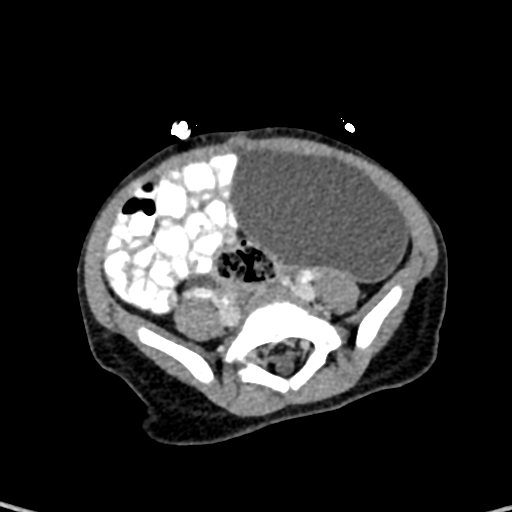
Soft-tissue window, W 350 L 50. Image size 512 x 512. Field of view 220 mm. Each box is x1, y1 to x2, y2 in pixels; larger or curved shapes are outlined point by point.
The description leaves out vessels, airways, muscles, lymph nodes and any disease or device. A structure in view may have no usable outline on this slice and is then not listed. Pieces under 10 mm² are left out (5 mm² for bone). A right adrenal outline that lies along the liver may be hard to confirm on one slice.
Axial CT image, 2 y, girl, contrast given.
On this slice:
Small intestine: outline [227, 151, 236, 153, 227, 185, 235, 231, 211, 254, 210, 270, 188, 277, 175, 287, 177, 304, 169, 313, 150, 313, 123, 301, 113, 290, 103, 269, 104, 252, 121, 202, 144, 181, 168, 168]
Large intestine: outline [238, 236, 258, 246, 272, 257, 280, 271, 277, 281, 262, 287, 229, 289, 214, 280, 212, 277, 214, 255, 233, 237]
Urinary bladder: outline [248, 147, 335, 156, 356, 164, 377, 179, 398, 202, 409, 222, 404, 251, 392, 272, 382, 279, 366, 281, 335, 270, 289, 267, 247, 237, 236, 222, 230, 187, 240, 154]
Bones: outline [141, 328, 145, 328, 167, 340, 196, 353, 209, 367, 212, 373, 212, 378, 208, 382, 201, 381, 179, 360, 160, 349, 144, 343, 140, 339, 138, 334, 138, 331]; outline [284, 302, 325, 321, 335, 330, 340, 343, 326, 354, 324, 362, 297, 389, 289, 387, 282, 392, 260, 383, 244, 381, 239, 372, 251, 363, 289, 381, 315, 351, 312, 341, 291, 336, 257, 345, 240, 360, 234, 358, 228, 361, 226, 355, 254, 311]; outline [396, 286, 398, 286, 401, 290, 399, 299, 384, 317, 369, 344, 363, 348, 360, 347, 356, 341, 361, 322]
Skin surface: outline [270, 126, 304, 128, 354, 146, 398, 176, 433, 217, 444, 241, 448, 266, 446, 305, 435, 358, 429, 368, 413, 381, 336, 409, 283, 421, 213, 444, 180, 446, 164, 443, 149, 431, 131, 390, 98, 362, 88, 343, 77, 293, 77, 267, 85, 236, 96, 213, 113, 190, 178, 130, 221, 131]